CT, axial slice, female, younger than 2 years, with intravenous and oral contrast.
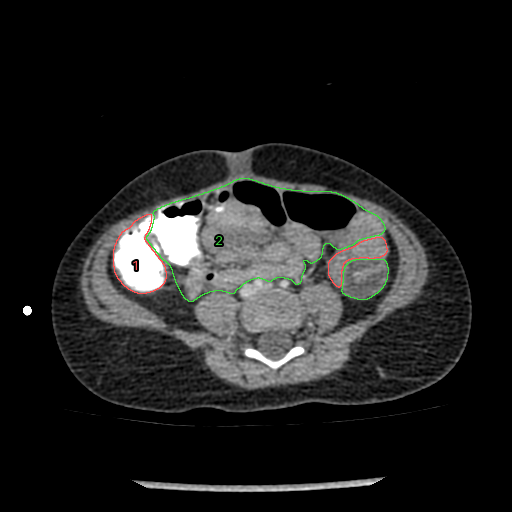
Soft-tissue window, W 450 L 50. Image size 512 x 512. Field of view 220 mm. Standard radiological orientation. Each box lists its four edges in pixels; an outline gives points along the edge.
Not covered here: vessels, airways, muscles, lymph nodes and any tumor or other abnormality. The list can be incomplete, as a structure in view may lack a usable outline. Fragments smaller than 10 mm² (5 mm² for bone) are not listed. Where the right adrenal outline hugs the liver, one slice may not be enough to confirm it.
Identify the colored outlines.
1: large intestine
2: small intestine
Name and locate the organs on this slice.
Small intestine: outline (239, 178) (292, 190) (336, 192) (377, 215) (385, 229) (379, 235) (360, 239) (341, 249) (326, 243) (319, 259) (312, 263) (303, 261) (305, 269) (298, 284) (283, 277) (271, 281) (258, 277) (247, 281) (234, 293) (215, 290) (188, 301) (181, 294) (170, 266) (146, 239) (154, 218) (152, 213) (161, 206); left=341, top=259, right=388, bottom=299; 36.3 cm²
Large intestine: outline (146, 214) (151, 214) (151, 223) (144, 238) (164, 264) (166, 278) (159, 288) (146, 293) (137, 293) (128, 289) (117, 278) (113, 266) (113, 249) (121, 232); outline (375, 237) (382, 237) (385, 240) (387, 248) (386, 253) (380, 257) (360, 257) (347, 260) (343, 264) (341, 271) (341, 285) (339, 287) (336, 286) (328, 275) (329, 260) (336, 253) (350, 248) (363, 240); 7.4 cm²
Bones: outline (298, 346) (303, 349) (303, 352) (298, 355) (295, 355) (276, 368) (271, 367) (255, 357) (250, 357) (245, 353) (247, 349) (253, 349) (259, 352) (265, 358) (273, 362) (276, 362) (282, 359) (293, 348)
Skin surface: outline (270, 143) (304, 146) (354, 164) (405, 198) (441, 231) (463, 267) (470, 293) (469, 333) (458, 360) (444, 376) (428, 387) (392, 401) (369, 405) (308, 404) (252, 413) (206, 409) (155, 413) (122, 407) (94, 394) (77, 379) (65, 362) (50, 314) (56, 272) (73, 239) (120, 189) (161, 162) (194, 151) (240, 150)